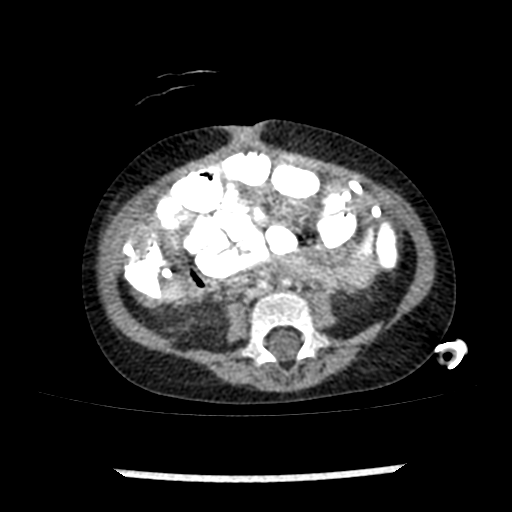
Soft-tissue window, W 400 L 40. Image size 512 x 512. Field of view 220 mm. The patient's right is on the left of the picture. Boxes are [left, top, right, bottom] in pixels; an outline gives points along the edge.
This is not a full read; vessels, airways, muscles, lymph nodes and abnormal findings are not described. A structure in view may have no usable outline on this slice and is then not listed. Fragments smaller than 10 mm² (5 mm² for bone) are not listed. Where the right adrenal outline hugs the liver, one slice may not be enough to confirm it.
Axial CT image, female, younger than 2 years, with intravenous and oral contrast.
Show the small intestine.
Outline 243,149 258,150 311,172 349,180 375,193 390,208 399,224 400,250 396,268 377,277 366,287 350,292 303,275 270,274 265,269 246,285 228,287 189,264 179,233 162,225 152,214 154,205 181,176.
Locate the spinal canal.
At [267, 330, 299, 360].
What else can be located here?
- Large intestine: outline 144,214 149,214 162,227 177,234 187,264 195,267 205,278 215,281 219,285 218,290 200,301 182,296 154,308 144,307 136,300 124,274 123,247 126,238
- Skeleton: outline 279,292 293,294 305,303 313,328 311,335 322,344 314,348 312,356 298,359 298,352 305,341 304,333 292,325 278,325 271,328 262,338 263,347 275,360 259,364 256,360 260,354 258,352 253,356 243,354 251,343 253,315 256,306 263,298
- Outer skin contour: outline 261,122 309,126 344,136 368,148 399,170 437,217 451,255 453,308 447,324 427,335 424,359 404,375 365,389 287,401 195,399 149,389 129,379 100,346 88,318 82,272 88,230 107,190 134,159 172,136 223,126 248,127